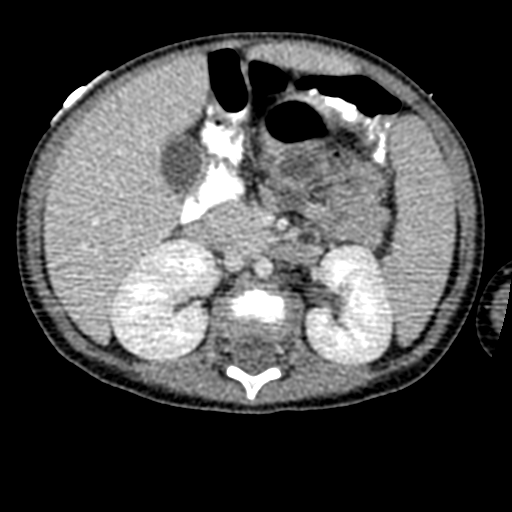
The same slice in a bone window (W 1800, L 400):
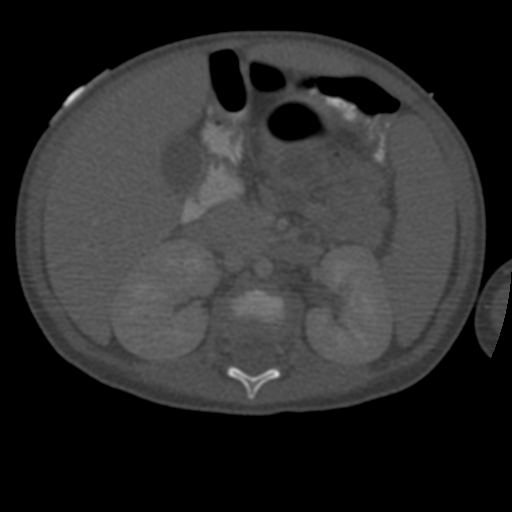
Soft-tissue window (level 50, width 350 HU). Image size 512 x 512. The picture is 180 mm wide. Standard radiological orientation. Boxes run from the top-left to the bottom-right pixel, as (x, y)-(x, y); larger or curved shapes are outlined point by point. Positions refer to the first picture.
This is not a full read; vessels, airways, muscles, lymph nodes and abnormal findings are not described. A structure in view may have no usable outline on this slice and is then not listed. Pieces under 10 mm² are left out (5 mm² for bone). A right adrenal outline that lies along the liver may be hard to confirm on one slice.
Transverse CT slice, boy under 2 years old, with intravenous and oral contrast.
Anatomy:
- Spinal canal: outline (250, 329) (258, 329) (267, 332) (273, 338) (277, 348) (276, 356) (272, 364) (266, 370) (257, 375) (252, 375) (241, 369) (234, 363) (231, 357) (231, 347) (235, 338) (241, 332)
- Liver: outline (193, 53) (202, 53) (205, 61) (207, 95) (202, 112) (191, 127) (168, 135) (157, 151) (159, 176) (180, 199) (175, 228) (167, 239) (149, 248) (124, 274) (109, 309) (109, 340) (102, 345) (86, 335) (63, 310) (50, 282) (43, 243) (44, 209) (50, 176) (66, 141) (100, 100) (132, 78); outline (268, 43) (292, 44) (327, 52) (346, 60) (353, 66) (353, 69) (343, 71) (303, 70) (269, 59) (251, 57) (247, 52) (252, 46)
- Gallbladder: outline (179, 133) (188, 134) (197, 140) (204, 162) (196, 183) (189, 191) (182, 195) (179, 195) (166, 184) (159, 168) (159, 155) (164, 142) (170, 136)
- Spleen: outline (408, 113) (418, 115) (427, 123) (442, 152) (453, 187) (456, 235) (451, 266) (437, 304) (420, 333) (402, 347) (398, 342) (381, 264) (397, 219) (389, 137) (394, 123)
- Stomach: outline (286, 95) (299, 96) (316, 104) (334, 124) (335, 136) (321, 145) (284, 148) (271, 148) (265, 145) (260, 132) (262, 118) (266, 110) (276, 100)
- Pancreas: outline (232, 200) (241, 200) (260, 211) (263, 223) (272, 232) (271, 242) (263, 251) (252, 255) (241, 255) (220, 246) (216, 241) (208, 223) (207, 215) (217, 207)
- Duodenum: (182, 218)-(218, 249); (268, 241)-(300, 263)
- Small intestine: outline (338, 145) (366, 158) (387, 181) (388, 191) (381, 205) (391, 210) (392, 217) (374, 250) (363, 244) (323, 237) (299, 212) (273, 213) (258, 192) (265, 173) (257, 158) (262, 147) (285, 150); (294, 242)-(325, 264)
- Large intestine: outline (221, 46) (236, 47) (246, 57) (303, 72) (362, 73) (392, 90) (403, 100) (405, 107) (389, 129) (387, 167) (384, 169) (375, 164) (362, 146) (315, 101) (296, 93) (286, 93) (268, 105) (256, 131) (245, 142) (244, 157) (240, 163) (246, 185) (245, 195) (226, 200) (202, 217) (178, 225) (183, 197) (197, 185) (205, 165) (198, 134) (209, 95) (205, 54)
- Right kidney: outline (179, 237) (205, 245) (215, 259) (205, 279) (176, 306) (177, 309) (192, 305) (206, 308) (208, 321) (205, 333) (199, 344) (186, 355) (163, 361) (142, 359) (127, 351) (116, 339) (111, 324) (112, 303) (124, 277) (141, 257) (158, 244)
- Left kidney: outline (347, 244) (362, 246) (374, 254) (392, 317) (392, 333) (386, 350) (376, 359) (361, 364) (337, 363) (323, 357) (311, 347) (305, 334) (306, 315) (310, 308) (322, 306) (336, 321) (344, 314) (344, 300) (327, 285) (321, 262) (329, 251)
- Bones: (227, 366)-(280, 399); outline (255, 289) (264, 291) (270, 296) (278, 296) (281, 298) (283, 301) (283, 316) (281, 318) (276, 318) (274, 321) (263, 321) (259, 317) (255, 317) (251, 314) (247, 316) (235, 315) (234, 310) (231, 307) (233, 305) (232, 300) (243, 296) (247, 291) (252, 291)
- Skin surface: outline (264, 31) (313, 33) (357, 46) (396, 68) (436, 102) (463, 138) (475, 165) (490, 259) (483, 265) (474, 304) (455, 342) (424, 375) (397, 391) (340, 407) (274, 413) (222, 413) (159, 403) (114, 387) (83, 371) (66, 359) (43, 332) (24, 293) (16, 257) (15, 223) (22, 181) (45, 129) (57, 122) (83, 94) (115, 74) (119, 65) (174, 42)